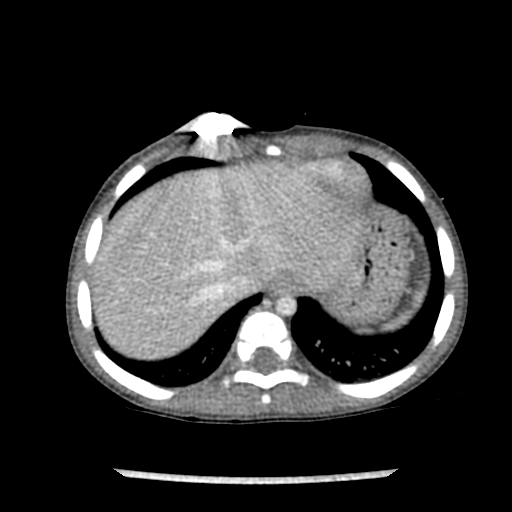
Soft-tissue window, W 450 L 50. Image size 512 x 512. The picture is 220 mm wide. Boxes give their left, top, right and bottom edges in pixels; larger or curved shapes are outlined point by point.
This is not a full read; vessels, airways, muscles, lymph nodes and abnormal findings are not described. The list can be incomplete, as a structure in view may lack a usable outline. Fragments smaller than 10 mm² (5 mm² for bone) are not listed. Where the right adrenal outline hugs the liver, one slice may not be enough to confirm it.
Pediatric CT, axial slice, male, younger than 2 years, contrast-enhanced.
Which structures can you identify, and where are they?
Spinal canal at left=253, top=349, right=277, bottom=373. Right lung: outline (257, 295) (259, 300) (251, 304) (239, 318) (233, 339) (220, 362) (213, 370) (198, 379) (181, 384) (158, 383) (130, 370) (113, 355) (124, 360) (142, 363) (159, 363) (175, 358) (194, 346) (232, 308); outline (178, 158) (196, 158) (204, 160) (208, 163) (202, 166) (185, 168) (170, 173) (147, 185) (130, 196) (124, 198) (127, 192) (137, 182) (156, 167). Left lung: outline (358, 155) (380, 164) (422, 207) (435, 236) (442, 295) (429, 338) (407, 362) (383, 371) (372, 364) (355, 366) (349, 359) (342, 362) (332, 358) (338, 366) (345, 366) (338, 372) (313, 362) (294, 338) (292, 320) (298, 311) (298, 301) (301, 298) (314, 301) (331, 321) (352, 336) (391, 336) (404, 330) (421, 311) (433, 275) (425, 236) (408, 213) (376, 196) (370, 174) (356, 158). Heart: outline (323, 157) (344, 157) (352, 160) (365, 171) (371, 184) (371, 192) (368, 196) (346, 219) (330, 229) (311, 224) (303, 214) (297, 198) (302, 168). Esophagus at left=274, top=274, right=298, bottom=292. Liver at outline (282, 160) (297, 162) (295, 198) (302, 216) (313, 228) (331, 232) (351, 224) (357, 226) (359, 242) (347, 272) (324, 293) (311, 291) (295, 272) (280, 272) (267, 285) (222, 311) (189, 345) (174, 353) (142, 358) (118, 350) (106, 338) (96, 318) (92, 276) (100, 244) (120, 209) (145, 190) (180, 174) (230, 170). Spleen at left=356, top=328, right=372, bottom=332; outline (424, 270) (428, 271) (426, 285) (421, 300) (413, 314) (400, 325) (389, 329) (382, 329) (381, 327) (383, 325) (402, 315) (410, 306) (415, 297) (420, 277). The stomach is at outline (364, 206) (390, 212) (405, 221) (410, 233) (409, 269) (399, 298) (389, 314) (367, 325) (351, 326) (331, 312) (327, 296) (351, 273) (358, 261). Skeleton at left=77, top=281, right=91, bottom=327; left=85, top=217, right=102, bottom=263; outline (95, 350) (101, 352) (118, 367) (129, 374) (158, 388) (173, 393) (171, 396) (165, 399) (153, 399) (131, 390) (113, 378) (100, 365) (94, 354); left=115, top=165, right=144, bottom=196; outline (284, 369) (290, 369) (298, 374) (306, 376) (306, 383) (303, 385) (295, 381) (282, 381) (267, 388) (244, 381) (233, 381) (228, 387) (224, 387) (221, 384) (221, 381) (225, 376) (233, 377) (240, 370) (252, 371) (266, 376) (278, 370); left=237, top=312, right=291, bottom=361; left=262, top=395, right=269, bottom=402; left=268, top=146, right=279, bottom=153; outline (411, 366) (415, 366) (415, 370) (405, 380) (385, 393) (375, 397) (360, 398) (344, 393) (339, 388) (340, 385) (353, 385) (372, 382); outline (389, 162) (399, 164) (413, 177) (423, 193) (423, 200) (416, 196) (392, 172) (387, 165); outline (448, 294) (451, 294) (453, 296) (453, 313) (448, 328) (443, 337) (435, 345) (434, 330) (440, 314) (442, 304); left=437, top=228, right=454, bottom=276. Outer skin contour at outline (208, 113) (222, 114) (246, 126) (264, 130) (307, 125) (352, 132) (389, 147) (426, 181) (445, 209) (459, 241) (466, 271) (467, 301) (463, 326) (454, 347) (420, 384) (384, 407) (358, 415) (315, 421) (224, 424) (170, 418) (146, 411) (111, 391) (85, 367) (70, 339) (65, 307) (68, 265) (82, 219) (101, 187) (120, 165) (147, 146).